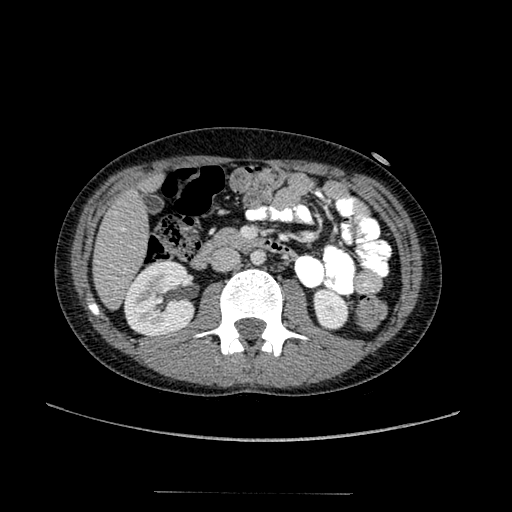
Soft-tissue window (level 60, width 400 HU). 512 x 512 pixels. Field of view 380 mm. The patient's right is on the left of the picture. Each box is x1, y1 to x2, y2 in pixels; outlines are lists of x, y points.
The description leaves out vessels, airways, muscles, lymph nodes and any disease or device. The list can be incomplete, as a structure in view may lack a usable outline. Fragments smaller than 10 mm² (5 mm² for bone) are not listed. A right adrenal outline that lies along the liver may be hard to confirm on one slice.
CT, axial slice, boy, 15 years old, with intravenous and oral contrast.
On this slice:
Liver: outline [161, 173, 164, 178, 156, 190, 149, 193, 141, 190, 139, 192, 148, 220, 145, 248, 140, 265, 119, 306, 111, 310, 100, 298, 93, 277, 94, 250, 100, 223, 108, 208, 123, 192]. The right kidney is at outline [166, 260, 181, 264, 187, 274, 184, 282, 166, 287, 156, 295, 155, 308, 160, 311, 170, 300, 184, 298, 192, 303, 193, 315, 189, 322, 180, 329, 158, 335, 145, 335, 129, 326, 124, 313, 124, 300, 132, 282, 145, 268, 155, 262]. Gallbladder at outline [141, 193, 159, 198, 162, 202, 160, 208, 153, 213, 150, 212]. The large intestine is at outline [204, 165, 223, 166, 226, 182, 223, 191, 213, 198, 211, 209, 197, 219, 196, 230, 202, 244, 186, 261, 174, 256, 144, 264, 151, 231, 173, 205, 160, 192, 167, 175, 176, 168]; x1=229 y1=164 x2=289 y2=207; x1=354 y1=295 x2=388 y2=330. Duodenum: outline [219, 237, 242, 237, 249, 239, 261, 238, 276, 240, 289, 247, 297, 255, 297, 259, 295, 260, 287, 254, 279, 254, 263, 247, 256, 247, 248, 252, 243, 253, 234, 247, 220, 246, 211, 253, 203, 268, 193, 268, 190, 263, 198, 251, 208, 241]. The pancreas is at x1=214 y1=226 x2=239 y2=235. Small intestine: outline [297, 173, 305, 173, 317, 182, 343, 184, 353, 197, 373, 208, 373, 216, 381, 225, 379, 235, 392, 247, 390, 270, 383, 278, 379, 292, 347, 295, 329, 286, 307, 288, 300, 281, 294, 264, 302, 255, 319, 259, 326, 246, 352, 252, 340, 231, 333, 201, 319, 188, 314, 187, 301, 197, 313, 215, 314, 225, 250, 221, 244, 217, 245, 210, 268, 206, 274, 195, 285, 188, 291, 176]. The left kidney is at x1=313 y1=289 x2=348 y2=329. Skeleton at x1=89 y1=304 x2=98 y2=313; outline [251, 269, 264, 271, 273, 278, 282, 295, 282, 325, 288, 331, 306, 338, 286, 338, 281, 345, 281, 351, 276, 356, 272, 350, 268, 352, 262, 349, 266, 340, 261, 335, 266, 323, 256, 317, 243, 317, 234, 322, 238, 333, 237, 339, 243, 348, 239, 352, 224, 354, 221, 350, 220, 337, 214, 332, 197, 336, 215, 330, 220, 325, 222, 319, 220, 297, 224, 288, 236, 274]. The outer skin contour is at outline [217, 127, 291, 132, 345, 146, 381, 161, 415, 199, 437, 242, 441, 288, 427, 329, 398, 363, 364, 383, 331, 393, 307, 396, 242, 394, 202, 399, 165, 393, 122, 377, 102, 364, 78, 339, 60, 306, 54, 277, 58, 237, 72, 203, 96, 173, 126, 152, 179, 132].